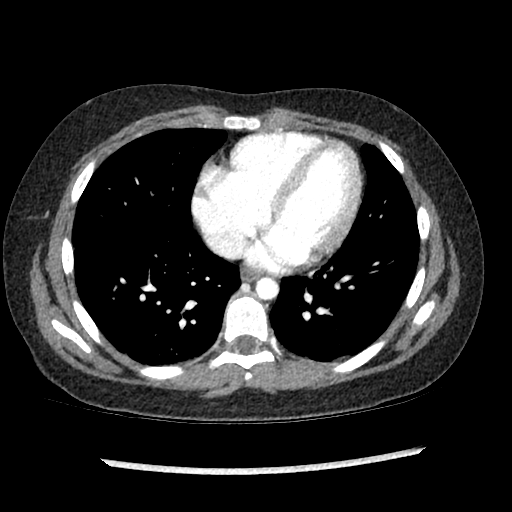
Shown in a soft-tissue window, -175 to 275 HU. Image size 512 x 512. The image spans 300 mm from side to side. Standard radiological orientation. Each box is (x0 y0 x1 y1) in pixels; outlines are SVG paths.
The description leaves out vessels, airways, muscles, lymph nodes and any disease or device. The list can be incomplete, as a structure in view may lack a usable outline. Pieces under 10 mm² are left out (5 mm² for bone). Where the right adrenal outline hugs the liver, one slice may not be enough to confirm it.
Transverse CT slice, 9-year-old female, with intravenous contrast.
On this slice:
| Organ or tissue | Where |
|---|---|
| Right lung | outline M187 128L220 130L226 134L225 140L197 172L189 200V215L191 230L201 243L212 254L237 267L239 284L229 293L219 330L204 351L181 356L176 352L170 359L144 363L121 351L105 335L80 298L74 261L77 246L72 242L76 209L94 173L123 146L160 130Z with a hole M148 267L152 283L158 290L148 292L146 296L150 300L142 304L137 298L140 291L135 286L145 282Z with a hole M121 275L130 285H121L113 292L111 289Z with a hole M191 297L198 304L187 313L196 319V324L188 323L180 330L177 327L178 312Z |
| Heart | outline M268 132H306L336 138L353 150L361 168L359 203L345 237L323 261L301 271L269 272L222 257L205 244L193 217L194 191L209 159L234 140Z |
| Spinal canal | (236 336 255 353) |
| Esophagus | (240 268 258 281) |
| Left lung | outline M367 144L376 148L397 171L411 199L419 236L413 278L391 320L370 343L354 353H337L328 361L313 359L308 351L301 355L281 343L274 332L270 313L284 278L296 276L324 280L334 270L330 260L348 237L368 185V171L362 156V148Z with a hole M345 273L355 275L341 290H335L331 284Z with a hole M306 286L314 296L313 307L329 306L333 317L313 314L308 322L303 320L300 314L307 305L301 295Z |
| Bones | outline M53 320H57L63 325L73 330L85 342L89 347L90 351L86 352L74 341L63 336L58 332L52 325Z; (61 239 73 273); outline M91 162L93 163L91 175L78 198L75 201H72L71 191L73 185L78 176Z; outline M75 301L85 310L97 328L99 338L98 342L90 336L80 323L74 310L73 303Z; (141 366 182 379); outline M264 350L272 354L274 357L272 361L258 362L248 368L242 367L239 364L233 362H226L218 366L210 367L211 362L225 351L242 355H251L254 353L262 352Z; (224 117 259 129); (224 296 267 342); (245 372 251 379); (270 338 278 352); outline M380 342H383V344L379 350L367 361L356 368L345 372L336 371L334 369L336 366L351 359L374 344Z; (380 143 403 172); outline M422 268L424 270V281L422 288L415 302L409 307L406 302L408 293L418 272Z; (414 301 434 324); (418 207 430 238) |
| Skin surface | outline M145 84H182L243 94L299 88H340L381 98L412 117L438 144L459 176L477 219L483 250V286L477 316L464 346L445 372L420 391L365 411L279 423L149 419L83 403L52 383L34 362L10 312L1 284V231L20 181L55 127L74 109L96 96Z |